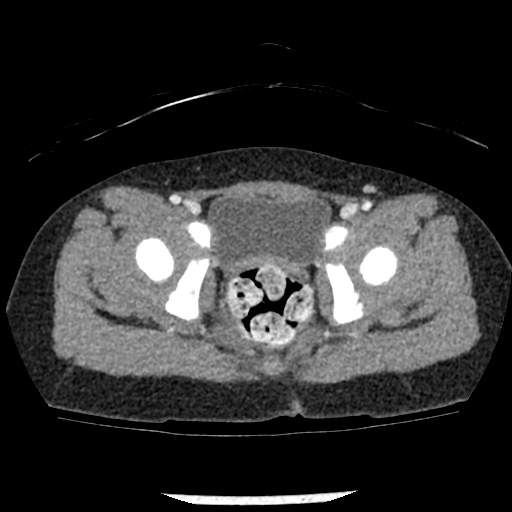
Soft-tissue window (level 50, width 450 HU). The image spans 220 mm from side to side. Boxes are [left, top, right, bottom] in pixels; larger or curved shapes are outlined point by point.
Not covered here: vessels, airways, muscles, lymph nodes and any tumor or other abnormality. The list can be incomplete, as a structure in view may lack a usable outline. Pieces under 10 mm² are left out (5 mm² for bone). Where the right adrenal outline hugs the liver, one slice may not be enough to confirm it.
Pediatric CT, axial slice, 3-year-old girl, with intravenous and oral contrast.
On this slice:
| Structure | Location |
|---|---|
| Urinary bladder | outline 229,195 268,199 316,196 326,200 332,212 318,258 307,265 270,256 249,259 229,267 219,265 211,246 208,210 216,198 |
| Rectum | outline 260,262 276,264 299,275 314,293 313,312 303,331 289,346 272,353 251,351 239,342 230,325 225,304 226,286 232,274 |
| Right femoral head | [136, 238, 172, 280] |
| Left femoral head | [360, 247, 396, 284] |
| Other bones | outline 203,258 208,260 208,266 199,288 197,316 192,319 185,319 170,313 166,309 166,302 170,294 176,288 178,281 185,272 189,263 192,260 199,260; [188, 222, 210, 247]; [326, 226, 347, 249]; [326, 264, 362, 323] |
| Skin surface | outline 256,146 308,150 397,172 456,198 484,222 510,256 507,298 510,303 483,371 468,394 446,407 396,417 283,418 245,424 121,421 69,412 49,402 22,358 7,312 20,264 44,222 73,196 123,170 151,162 |